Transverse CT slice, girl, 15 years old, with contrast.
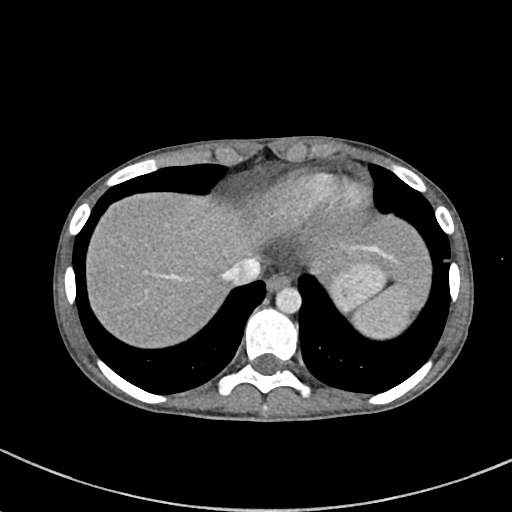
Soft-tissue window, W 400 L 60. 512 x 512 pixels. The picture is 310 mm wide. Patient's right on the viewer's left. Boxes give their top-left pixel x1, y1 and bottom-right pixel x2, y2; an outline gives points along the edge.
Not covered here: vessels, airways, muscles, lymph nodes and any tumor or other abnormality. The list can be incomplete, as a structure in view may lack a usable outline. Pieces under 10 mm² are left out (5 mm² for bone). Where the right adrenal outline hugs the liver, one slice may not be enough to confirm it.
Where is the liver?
Outline [148, 193, 214, 198, 266, 239, 292, 232, 313, 218, 326, 214, 355, 218, 374, 211, 400, 219, 415, 229, 428, 252, 431, 269, 427, 297, 422, 306, 414, 310, 409, 301, 408, 285, 384, 266, 368, 260, 348, 263, 328, 283, 324, 283, 300, 250, 277, 245, 262, 256, 249, 255, 239, 259, 221, 274, 231, 286, 229, 291, 209, 319, 189, 337, 155, 347, 128, 343, 112, 334, 92, 308, 87, 285, 87, 255, 93, 234, 105, 212, 119, 201]; about 100.4 cm² on this slice.
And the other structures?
- Spinal canal: x1=254 y1=354 x2=282 y2=374
- Right lung: outline [199, 164, 215, 164, 224, 169, 204, 193, 158, 189, 124, 195, 103, 210, 93, 226, 85, 250, 85, 293, 91, 313, 108, 334, 138, 350, 163, 350, 187, 342, 210, 323, 233, 290, 253, 282, 264, 284, 265, 294, 247, 316, 237, 348, 224, 367, 194, 387, 172, 393, 153, 393, 117, 373, 92, 346, 76, 303, 76, 274, 72, 262, 74, 243, 96, 203, 113, 186, 163, 168]; about 41.8 cm² on this slice
- Left lung: outline [372, 164, 394, 174, 429, 203, 435, 221, 449, 243, 449, 256, 441, 260, 449, 266, 449, 305, 441, 334, 429, 356, 416, 370, 396, 385, 377, 393, 341, 389, 321, 381, 310, 371, 300, 345, 302, 294, 298, 288, 300, 277, 312, 276, 344, 320, 371, 342, 394, 340, 418, 319, 432, 291, 432, 255, 414, 225, 393, 211, 383, 212, 377, 207, 374, 200, 376, 184, 370, 172]; about 46.3 cm² on this slice
- Heart: outline [326, 159, 347, 160, 367, 171, 371, 179, 372, 202, 365, 212, 358, 215, 321, 213, 286, 232, 265, 236, 215, 194, 218, 184, 253, 168]; about 30.9 cm² on this slice
- Esophagus: x1=267 y1=273 x2=290 y2=292; about 1.2 cm² on this slice
- Spleen: x1=352 y1=281 x2=412 y2=339; about 8.7 cm² on this slice
- Stomach: x1=329 y1=262 x2=388 y2=313; about 7.4 cm² on this slice
- Skeleton: x1=64 y1=267 x2=75 y2=303; outline [83, 204, 86, 204, 88, 206, 89, 214, 81, 228, 76, 233, 73, 234, 69, 230, 70, 222, 76, 210]; outline [99, 361, 130, 384, 150, 394, 161, 396, 165, 398, 165, 400, 150, 403, 142, 401, 126, 393, 104, 375, 98, 365]; outline [147, 160, 154, 161, 155, 169, 130, 177, 118, 183, 111, 185, 108, 184, 107, 182, 109, 179, 120, 170, 134, 164, 145, 162]; outline [248, 365, 254, 371, 266, 376, 273, 375, 277, 372, 282, 373, 287, 370, 301, 384, 307, 387, 309, 391, 306, 395, 304, 395, 300, 389, 290, 385, 281, 385, 274, 387, 266, 392, 263, 392, 252, 383, 240, 382, 236, 384, 227, 394, 224, 395, 220, 393, 220, 381, 226, 376, 238, 373]; x1=246 y1=309 x2=296 y2=360; outline [428, 362, 430, 362, 431, 365, 427, 373, 405, 393, 386, 403, 380, 404, 372, 403, 370, 401, 370, 399, 374, 396, 386, 392, 408, 379]; outline [394, 166, 404, 168, 415, 174, 423, 183, 425, 189, 421, 191, 409, 185, 396, 174, 394, 171]; x1=436 y1=206 x2=453 y2=233; x1=449 y1=263 x2=460 y2=300
- Outer skin contour: outline [287, 136, 327, 136, 369, 144, 414, 168, 450, 201, 463, 227, 473, 275, 471, 322, 453, 363, 429, 388, 397, 407, 376, 413, 311, 421, 233, 421, 159, 413, 130, 405, 101, 389, 69, 354, 54, 312, 52, 279, 56, 251, 62, 228, 74, 204, 101, 178, 153, 150, 206, 140]